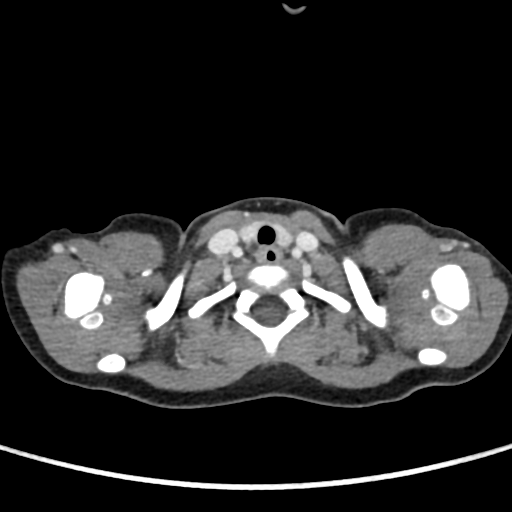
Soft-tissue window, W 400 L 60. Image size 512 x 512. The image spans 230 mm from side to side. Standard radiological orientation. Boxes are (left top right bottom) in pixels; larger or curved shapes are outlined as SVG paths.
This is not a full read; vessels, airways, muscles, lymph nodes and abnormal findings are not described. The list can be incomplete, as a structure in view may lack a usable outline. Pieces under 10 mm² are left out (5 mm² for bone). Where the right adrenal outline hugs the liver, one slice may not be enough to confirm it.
Axial CT image, male aged 2, with contrast.
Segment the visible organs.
Spinal canal: outline M266 297H272L277 299L283 306V316L281 320L277 324L271 326L260 323L255 316L256 304L261 299Z
Esophagus: (255 247 284 264)
Bones: outline M83 272L100 276L103 280V288L97 305L88 312L89 314L99 313L102 317L101 323L94 328L84 327L80 323V320L84 317L83 315L71 318L65 313L66 284L73 275Z; (98 354 124 371); outline M180 275L183 276L182 286L173 313L161 325L154 329H151L146 317V313L149 310L155 308L159 304L171 284Z; outline M232 282L235 284V289L231 294L212 304L198 317L193 318L189 315V310L199 300L218 292Z; outline M291 288L294 289L304 301L303 307L308 314L279 340L275 351L271 354L266 350L262 340L258 336L235 319L234 314L237 311L236 303L242 291L249 290L256 293L257 297L244 314L261 326L273 328L279 325L294 311L280 295L282 292Z; outline M259 266H279L286 272V275L277 284L267 288L263 285H259L248 277L251 271Z; outline M304 280L326 291L337 294L349 303V309L346 312H342L324 299L308 293L303 288L302 285V282Z; outline M346 259L353 262L357 267L374 303L385 309V324L383 326H378L371 322L366 318L360 309L345 272L343 263Z; (419 348 445 364); outline M449 264L459 266L464 273L468 284L469 301L462 309L458 310L451 308L450 309L457 315V317L453 322L442 325L434 320L431 313L432 309L441 303L432 286L431 277L438 268Z
Skin surface: outline M254 197L298 200L341 215L371 208H401L473 238L510 266V346L488 368L468 381L426 389L382 405L335 407L274 397L216 407L174 409L79 387L57 378L29 352L1 306V253L42 234L59 229L94 230L133 213L188 220L225 204Z